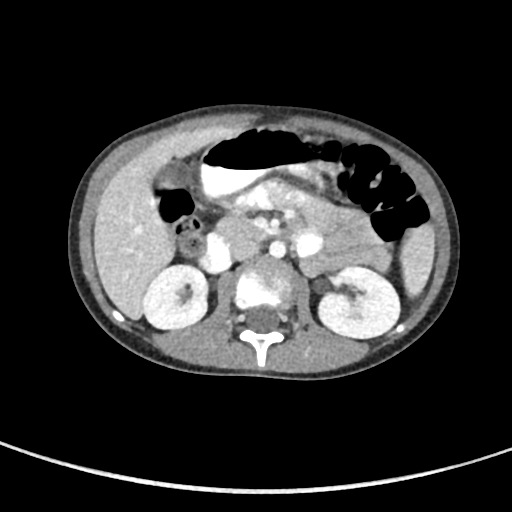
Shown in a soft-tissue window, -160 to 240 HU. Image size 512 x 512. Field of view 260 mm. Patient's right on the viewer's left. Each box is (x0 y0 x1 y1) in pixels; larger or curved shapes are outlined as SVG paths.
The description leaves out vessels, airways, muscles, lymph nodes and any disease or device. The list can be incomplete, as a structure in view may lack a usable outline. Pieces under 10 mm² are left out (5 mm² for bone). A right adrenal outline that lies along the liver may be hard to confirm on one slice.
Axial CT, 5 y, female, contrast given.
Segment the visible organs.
[{"structure": "liver", "location": ["outline M230 126L242 128L187 155L173 156L151 173L149 187L155 208L173 236L175 249L172 259L145 286L141 295V316L138 319L129 317L108 295L96 264L95 222L104 190L124 165L156 142L179 133Z"], "area": "26.1 cm²"},
{"structure": "right kidney", "location": ["outline M176 265L191 266L204 275L207 283L205 296L207 309L197 321L190 325L163 329L152 325L146 319L142 301L153 278L164 269Z"], "area": "8.8 cm²"},
{"structure": "gallbladder", "location": ["(152 161 191 186)"], "area": "2.2 cm²"},
{"structure": "large intestine", "location": ["(155 187 203 258)", "outline M330 138L345 143L372 142L385 148L414 179L417 190L429 205V219L407 231L398 241L385 243L362 209L350 203L342 192L328 188L321 153L324 141Z"], "area": "23.2 cm²"},
{"structure": "stomach", "location": ["outline M263 124L294 128L321 141L318 157L325 189L273 171L228 197L203 199L198 184V165L202 154L220 140Z"], "area": "17.1 cm²"},
{"structure": "duodenum", "location": ["(199 232 231 273)", "(270 230 291 241)"], "area": "3.2 cm²"},
{"structure": "pancreas", "location": ["(216 215 266 239)"], "area": "2.2 cm²"},
{"structure": "small intestine", "location": ["outline M272 177L280 178L310 195L322 196L336 206L362 211L378 239L394 248L387 272L382 273L368 265L349 264L315 277L304 275L293 245L292 226L303 218L297 207L240 210L230 203L233 197Z"], "area": "18.9 cm²"},
{"structure": "spinal canal", "location": ["(246 308 278 333)"]},
{"structure": "left kidney", "location": ["outline M349 267H360L375 272L390 283L397 295L399 303L397 319L388 330L379 335L372 337L344 335L330 329L320 318L318 306L326 294H341L353 301L356 294L366 293L338 279L339 272Z"], "area": "10.4 cm²"},
{"structure": "spleen", "location": ["(399 224 433 299)"], "area": "5.1 cm²"},
{"structure": "bones", "location": ["(114 313 121 319)", "(236 273 279 307)", "outline M246 330H250L259 334L278 332L282 336L281 340L271 343L267 347L265 353V361L262 365L258 363L255 348L249 342L243 340L240 337V335Z"]},
{"structure": "skin surface", "location": ["outline M222 103L296 105L338 112L401 141L437 173L457 218V276L442 312L409 346L377 365L328 379L207 375L173 369L145 359L114 340L95 321L76 289L68 259L70 210L82 176L104 148L127 132L178 112Z"]}]